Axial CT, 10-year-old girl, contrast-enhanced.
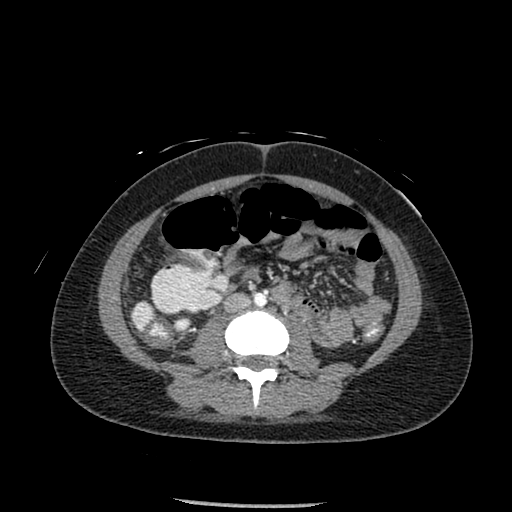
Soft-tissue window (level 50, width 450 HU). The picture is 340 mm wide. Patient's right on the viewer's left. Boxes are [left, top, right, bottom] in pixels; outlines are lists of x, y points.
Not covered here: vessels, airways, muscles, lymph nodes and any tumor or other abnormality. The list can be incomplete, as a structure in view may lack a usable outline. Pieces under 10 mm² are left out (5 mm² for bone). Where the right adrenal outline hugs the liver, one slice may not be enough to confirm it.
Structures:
| Organ or tissue | Where |
|---|---|
| Small intestine | outline 247,185 256,187 263,205 270,212 298,222 309,223 324,206 330,206 331,212 342,223 363,232 353,254 320,248 305,259 284,259 276,255 283,245 284,235 266,245 243,245 237,251 237,259 243,264 259,266 261,280 246,280 230,291 230,277 224,265 225,254 242,239 235,196; outline 357,261 374,266 373,292 389,301 393,307 383,318 371,319 355,328 350,340 342,345 326,347 315,342 301,328 291,312 275,302 271,296 274,286 283,281 290,281 299,285 320,308 350,306 363,302 368,299 368,295 353,281 |
| Large intestine | outline 210,194 225,195 233,202 240,234 235,244 222,249 222,269 228,280 227,288 216,304 189,318 169,347 156,349 140,338 131,312 138,302 151,299 153,276 175,252 162,238 160,224 165,214 175,206; [259, 182, 320, 221]; outline 335,203 344,204 361,213 367,221 367,227 365,229 359,229 343,221 333,211 332,206; [356, 232, 382, 263]; [362, 321, 385, 343] |
| Bones | [225, 311, 289, 355]; outline 238,367 246,367 253,371 261,371 265,368 270,368 274,370 276,373 276,377 273,380 267,379 261,384 259,399 255,405 253,401 252,386 246,379 239,378 234,369 |
| Skin surface | outline 293,139 325,144 378,173 412,203 438,241 459,281 471,321 471,362 465,382 453,402 440,415 417,429 377,439 334,443 244,443 157,435 108,421 79,405 64,389 54,369 50,351 52,315 60,286 72,261 109,207 151,169 193,148 231,140 267,144 |